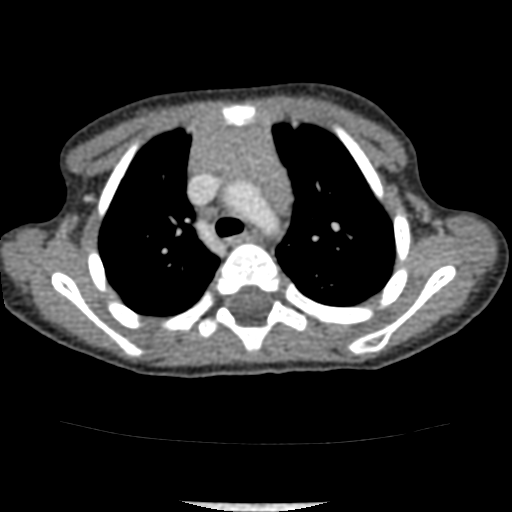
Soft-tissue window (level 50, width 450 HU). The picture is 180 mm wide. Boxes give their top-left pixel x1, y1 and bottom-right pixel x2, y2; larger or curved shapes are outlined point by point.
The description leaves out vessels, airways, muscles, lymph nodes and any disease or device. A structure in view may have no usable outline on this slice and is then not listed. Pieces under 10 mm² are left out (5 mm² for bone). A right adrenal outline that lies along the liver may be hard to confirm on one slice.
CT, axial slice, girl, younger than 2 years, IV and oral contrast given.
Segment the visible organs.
[{"structure": "vertebral canal", "location": ["x1=231 y1=289 x2=269 y2=322"]},
{"structure": "right lung", "location": ["outline [176, 130, 189, 138, 185, 197, 193, 214, 186, 215, 183, 223, 192, 228, 197, 239, 217, 258, 218, 263, 201, 294, 188, 307, 163, 315, 140, 313, 125, 302, 108, 279, 100, 254, 100, 230, 137, 154, 153, 139] with a hole [169, 214, 178, 220, 184, 231, 178, 238, 173, 237, 174, 227, 167, 218]"]},
{"structure": "left lung", "location": ["outline [280, 125, 293, 131, 313, 126, 336, 139, 354, 162, 391, 225, 393, 261, 389, 275, 380, 288, 359, 301, 337, 305, 307, 295, 278, 259, 276, 252, 292, 224, 296, 202, 288, 167, 274, 139, 273, 128] with a hole [333, 219, 350, 233, 356, 232, 351, 241, 342, 233, 331, 231, 329, 223]"]},
{"structure": "thymus", "location": ["outline [224, 126, 256, 126, 268, 132, 289, 183, 290, 202, 285, 213, 277, 210, 260, 182, 252, 175, 241, 173, 226, 176, 211, 170, 189, 170, 197, 131, 207, 127]"]},
{"structure": "esophagus", "location": ["x1=245 y1=231 x2=262 y2=243"]},
{"structure": "bone", "location": ["outline [57, 272, 67, 276, 75, 283, 84, 302, 100, 321, 139, 349, 140, 353, 137, 355, 133, 355, 126, 352, 109, 334, 91, 320, 71, 300, 60, 293, 54, 287, 51, 281, 52, 275]", "x1=88 y1=254 x2=104 y2=290", "outline [132, 147, 135, 147, 133, 155, 120, 178, 107, 207, 101, 213, 98, 207, 104, 188, 116, 166]", "x1=109 y1=303 x2=138 y2=328", "x1=167 y1=294 x2=211 y2=330", "x1=198 y1=320 x2=215 y2=337", "x1=217 y1=244 x2=278 y2=293", "outline [276, 302, 303, 316, 306, 320, 305, 327, 302, 330, 298, 330, 280, 320, 277, 320, 270, 326, 260, 346, 257, 349, 250, 351, 246, 348, 242, 340, 228, 326, 217, 318, 218, 310, 225, 308, 233, 317, 234, 323, 237, 326, 243, 328, 263, 328, 268, 325, 268, 316]", "x1=222 y1=105 x2=254 y2=125", "outline [290, 284, 292, 284, 302, 296, 318, 304, 330, 307, 362, 308, 369, 311, 369, 316, 363, 321, 348, 324, 324, 321, 319, 317, 304, 311, 286, 297, 286, 290]", "outline [339, 129, 342, 130, 358, 146, 367, 158, 381, 184, 381, 195, 378, 195, 375, 192, 356, 160, 339, 137]", "outline [448, 265, 452, 266, 455, 271, 453, 277, 433, 293, 420, 307, 401, 323, 390, 334, 387, 342, 380, 349, 375, 351, 363, 351, 359, 353, 355, 353, 350, 349, 349, 347, 356, 340, 382, 330, 401, 317, 417, 300, 431, 276, 440, 268]", "x1=381 y1=270 x2=406 y2=305", "x1=394 y1=216 x2=410 y2=259"]},
{"structure": "body surface (skin)", "location": ["outline [293, 82, 340, 87, 377, 105, 409, 140, 429, 192, 444, 204, 485, 218, 510, 239, 510, 275, 487, 305, 461, 329, 418, 353, 375, 368, 189, 378, 139, 373, 96, 359, 41, 334, 1, 304, 1, 233, 40, 220, 56, 209, 63, 191, 62, 155, 68, 142, 83, 127, 112, 110, 160, 94]"]}]